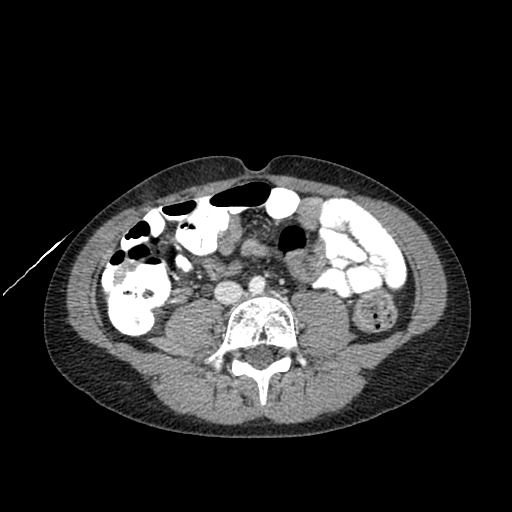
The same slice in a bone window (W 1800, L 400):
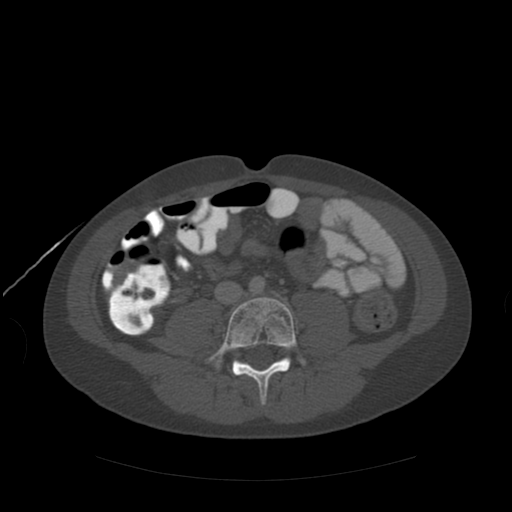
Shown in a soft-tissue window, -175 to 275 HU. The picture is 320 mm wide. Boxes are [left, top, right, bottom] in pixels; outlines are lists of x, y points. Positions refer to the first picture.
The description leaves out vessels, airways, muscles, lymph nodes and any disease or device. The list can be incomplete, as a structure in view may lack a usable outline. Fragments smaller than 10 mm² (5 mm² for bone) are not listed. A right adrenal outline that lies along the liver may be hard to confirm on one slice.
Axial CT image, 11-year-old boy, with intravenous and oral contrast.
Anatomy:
Small intestine: outline 253,180 289,188 300,199 318,196 325,201 345,197 357,202 401,248 407,272 403,286 395,292 383,283 379,287 355,292 350,297 340,297 326,286 315,289 312,285 328,266 326,240 317,231 310,231 295,212 282,219 274,219 266,213 264,205 247,208 238,214 242,234 235,248 226,256 220,254 217,247 211,254 198,256 178,243 160,253 149,240 125,249 121,246 124,233 153,208; [174, 254, 192, 271]; [240, 237, 274, 257]
Large intestine: outline 140,243 152,245 164,261 169,276 170,293 162,305 155,305 150,309 153,323 146,333 125,335 109,318 100,281 108,258 114,250 127,250; [201, 256, 242, 281]; [274, 220, 325, 283]; [352, 289, 397, 334]
Bones: outline 264,296 287,304 292,313 296,344 287,349 272,343 260,342 252,346 229,349 221,355 219,367 216,367 215,360 209,361 208,359 223,343 233,309 248,300; outline 285,357 288,357 290,359 290,365 286,371 276,372 270,376 268,380 265,397 266,399 264,404 262,404 260,401 257,382 253,378 245,374 235,375 231,371 232,362 235,359 240,362 247,363 257,370 262,370 275,361
Skin surface: outline 287,155 330,161 376,180 413,205 444,236 463,270 471,304 469,334 451,368 421,394 395,409 349,427 299,437 229,438 167,431 107,409 74,386 55,366 44,337 48,286 71,239 122,194 170,166 195,158 226,156 252,169 259,169